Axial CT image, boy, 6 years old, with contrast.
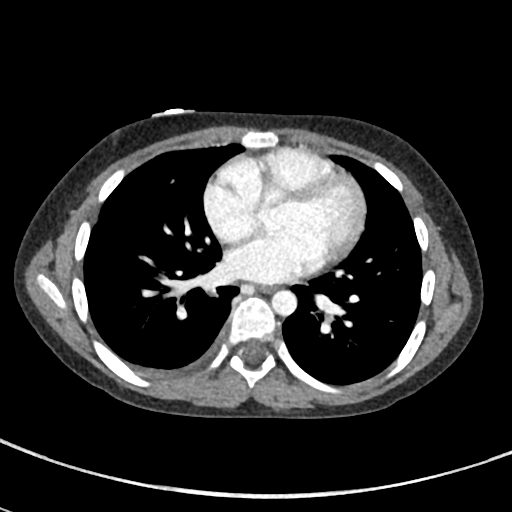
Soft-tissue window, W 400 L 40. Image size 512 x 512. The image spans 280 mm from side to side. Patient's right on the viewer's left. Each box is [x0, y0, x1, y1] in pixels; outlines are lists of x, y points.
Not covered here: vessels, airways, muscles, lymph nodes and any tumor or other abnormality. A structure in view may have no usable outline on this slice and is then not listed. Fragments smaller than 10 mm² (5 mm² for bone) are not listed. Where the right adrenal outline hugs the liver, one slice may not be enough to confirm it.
On this slice:
- Right lung: outline 233,144 241,150 211,172 201,194 205,221 221,251 213,266 202,273 183,277 182,269 170,272 144,253 135,254 159,283 155,288 137,286 141,297 151,301 152,310 172,299 175,302 175,319 182,322 188,317 186,301 190,291 198,290 208,298 218,298 219,289 228,286 236,289 229,300 229,312 206,349 183,365 155,367 130,361 117,353 100,334 86,293 84,260 102,208 129,174 158,156 186,150 224,148 with a hole 188,212 192,229 197,234 189,240 194,248 203,247 208,254 206,256 190,253 183,246 183,216 with a hole 164,221 176,234 174,238 163,233 161,225 with a hole 205,235 212,239 209,246 203,242; area 63.2 cm²
- Heart: outline 278,147 302,148 334,163 354,179 365,203 363,226 350,251 321,273 286,285 267,283 235,261 220,245 204,210 206,187 222,165 246,152; area 50.9 cm²
- Vertebral canal: outline 251,340 255,340 261,343 265,348 265,355 263,359 255,364 247,362 243,357 244,346 248,341
- Esophagus: [255, 284, 276, 297]
- Left lung: outline 337,155 347,155 368,165 400,193 411,214 423,261 419,315 401,351 381,373 344,386 322,382 303,370 290,355 281,335 283,320 297,305 292,287 343,258 363,226 365,203 362,192 355,180 334,162 333,157 with a hole 318,295 327,297 338,307 339,312 331,320 317,306 315,298; area 54.8 cm²
- Bone: outline 40,275 49,280 56,287 64,302 63,307 58,305 43,288 42,283 38,279; outline 75,279 81,282 85,292 87,302 87,312 85,320 80,318 74,304 72,284; outline 85,222 89,226 89,236 83,255 79,259 77,259 75,256 75,241 81,225; outline 95,342 101,344 111,352 136,376 146,382 147,385 134,384 120,377 111,370 98,355 94,344; outline 118,171 122,171 123,173 120,181 104,199 100,200 99,193 102,186 111,176; [212, 345, 227, 367]; outline 249,298 257,298 267,305 272,313 274,324 273,328 271,331 264,333 261,337 251,336 232,342 230,337 232,334 233,314 240,304; outline 270,355 273,358 274,365 265,374 257,379 251,387 248,384 247,379 241,373 233,368 230,364 231,359 234,356 237,356 241,360 243,368 245,370 251,372 260,371 262,369 262,364; outline 249,132 272,133 277,140 273,145 265,145 258,147 247,146 243,143 243,138; outline 282,343 285,346 287,353 291,359 305,373 318,382 335,391 325,391 318,389 295,375 289,369 278,352; [375, 163, 402, 190]; outline 420,322 423,322 425,329 423,337 417,349 411,359 400,370 390,375 389,374 397,366 398,358 412,332 417,324; [414, 218, 428, 249]; outline 430,270 434,275 434,287 432,297 429,303 426,304 421,298 421,290 424,276
- Body surface (skin): outline 171,109 343,116 379,126 409,143 432,166 455,198 471,232 479,261 483,286 481,315 471,339 459,356 425,386 387,407 358,415 317,419 194,417 151,411 116,399 68,368 37,334 18,302 14,266 22,238 50,191 95,144 122,126